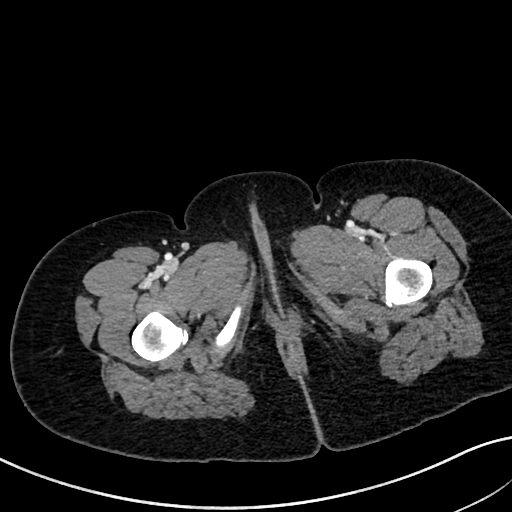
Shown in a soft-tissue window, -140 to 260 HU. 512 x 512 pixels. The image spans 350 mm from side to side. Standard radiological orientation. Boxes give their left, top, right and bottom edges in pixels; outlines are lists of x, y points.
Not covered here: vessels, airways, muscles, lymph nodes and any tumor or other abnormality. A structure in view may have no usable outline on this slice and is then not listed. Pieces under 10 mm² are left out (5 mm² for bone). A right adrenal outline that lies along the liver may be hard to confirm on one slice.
Axial CT, 10-year-old female, with contrast.
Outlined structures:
Right proximal femur at left=131, top=311, right=188, bottom=361. Left proximal femur at left=385, top=260, right=432, bottom=307. The other bones are at outline (238, 307) (240, 309) (239, 316) (237, 319) (233, 335) (227, 343) (222, 346) (219, 346) (216, 343) (216, 338) (224, 328) (234, 310). Skin surface: outline (396, 158) (425, 160) (451, 168) (482, 187) (511, 213) (510, 389) (477, 399) (450, 415) (433, 419) (380, 443) (348, 451) (326, 449) (307, 459) (287, 463) (166, 463) (127, 459) (59, 437) (26, 408) (16, 389) (10, 365) (12, 326) (31, 273) (60, 240) (88, 224) (125, 212) (151, 210) (178, 218) (205, 187) (235, 174) (284, 172) (312, 183) (344, 164).